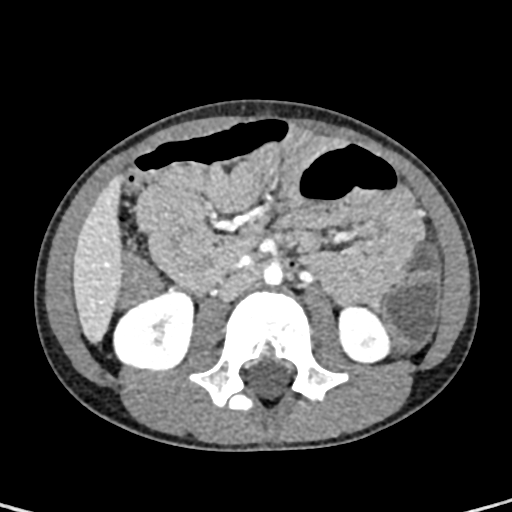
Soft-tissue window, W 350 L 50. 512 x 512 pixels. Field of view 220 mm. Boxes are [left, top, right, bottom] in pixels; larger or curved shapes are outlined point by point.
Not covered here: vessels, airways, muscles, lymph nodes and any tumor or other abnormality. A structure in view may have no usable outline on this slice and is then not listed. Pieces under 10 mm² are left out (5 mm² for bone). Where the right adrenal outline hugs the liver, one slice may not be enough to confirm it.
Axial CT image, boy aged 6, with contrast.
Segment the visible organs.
The liver is at outline 120,173 117,208 121,248 119,283 104,332 99,341 93,343 84,332 78,312 73,279 74,255 82,226 91,208 108,183; about 10.3 cm² on this slice. Small intestine at outline 295,124 318,134 351,140 379,154 393,165 401,182 415,198 415,211 423,224 424,235 409,247 395,279 381,296 379,312 361,303 347,306 336,303 309,270 300,266 292,271 280,259 294,255 297,252 295,246 285,247 268,237 238,257 228,274 202,297 188,292 152,260 147,236 137,223 137,204 157,173 180,164 190,164 203,169 219,165 229,174 236,163 267,146 285,142; about 61.3 cm² on this slice. The large intestine is at [116, 250, 164, 311]; outline 266,117 281,117 291,123 289,135 283,141 269,143 250,155 225,164 216,163 203,167 191,162 176,163 155,172 150,181 143,183 135,193 125,192 124,173 128,164 138,154 154,145 208,132 240,120; outline 421,240 433,244 439,256 439,314 435,329 427,342 417,351 397,357 392,352 391,336 382,319 382,308 386,294 398,277 410,249; about 22.1 cm² on this slice. Right kidney: outline 168,292 186,294 193,305 191,334 183,357 167,369 142,368 124,362 117,356 113,346 113,336 119,321 134,307; about 9.0 cm² on this slice. Left kidney at [338, 306, 389, 362]; about 4.2 cm² on this slice. The skeleton is at outline 262,293 283,294 294,300 306,317 310,350 315,362 329,372 347,375 345,381 326,390 321,399 312,399 292,388 298,369 292,361 278,357 268,339 259,355 243,362 238,370 243,387 232,395 249,399 251,405 247,409 231,408 229,398 222,406 217,405 203,386 190,379 192,374 206,372 219,361 226,340 226,327 237,305 250,295. Outer skin contour at outline 233,100 310,104 339,112 374,128 407,149 434,173 465,221 475,251 479,278 478,317 469,350 457,372 436,396 404,419 369,436 340,445 281,451 209,451 162,443 127,431 85,407 62,384 44,353 34,311 36,263 48,224 66,192 98,157 135,132 184,110.